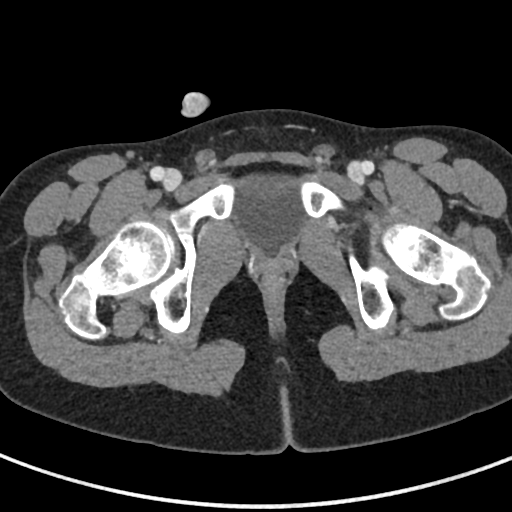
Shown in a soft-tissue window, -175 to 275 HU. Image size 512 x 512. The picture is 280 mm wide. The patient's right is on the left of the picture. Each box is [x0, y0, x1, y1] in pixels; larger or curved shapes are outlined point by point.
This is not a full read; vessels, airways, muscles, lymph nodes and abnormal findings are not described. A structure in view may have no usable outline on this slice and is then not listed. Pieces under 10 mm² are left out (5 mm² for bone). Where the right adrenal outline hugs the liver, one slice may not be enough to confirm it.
Axial CT, 13 y, male, contrast given.
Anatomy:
| Structure | Location |
|---|---|
| Right proximal femur | outline 139,220 152,222 171,238 174,254 167,270 159,278 135,289 117,295 99,296 95,316 107,328 105,335 99,339 78,335 64,321 60,298 74,276 81,274 98,257 122,226 |
| Urinary bladder | outline 257,172 293,176 306,217 303,232 297,242 272,258 262,258 254,253 240,236 233,220 238,186 247,175 |
| Rectum | [260, 273, 285, 292] |
| Left proximal femur | outline 395,223 413,224 475,259 491,285 478,310 457,320 445,319 440,315 438,306 452,300 457,294 456,290 448,283 430,284 421,281 394,263 381,239 385,228 |
| Other bones | outline 220,184 231,186 233,189 231,209 229,215 222,219 210,215 199,217 188,233 195,250 190,289 190,319 183,331 175,333 159,322 155,302 150,296 156,286 170,277 176,268 181,270 185,264 186,251 170,217 173,212 183,209; [302, 182, 340, 217]; outline 351,256 364,271 366,272 371,268 376,267 382,270 387,276 385,286 393,309 386,324 382,327 376,329 371,328 361,316 356,285 350,266 |
| Skin surface | outline 266,108 301,110 372,127 457,126 478,132 510,149 510,404 445,429 365,449 321,455 287,451 269,457 214,457 122,443 77,431 33,415 1,395 1,188 29,164 59,150 88,144 151,140 204,122 212,112 240,113; [184, 95, 208, 117] |